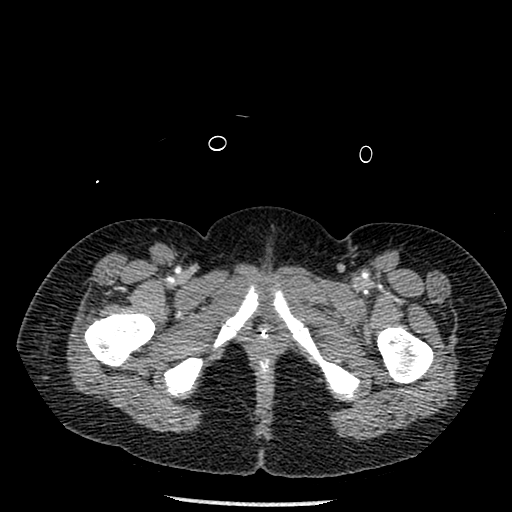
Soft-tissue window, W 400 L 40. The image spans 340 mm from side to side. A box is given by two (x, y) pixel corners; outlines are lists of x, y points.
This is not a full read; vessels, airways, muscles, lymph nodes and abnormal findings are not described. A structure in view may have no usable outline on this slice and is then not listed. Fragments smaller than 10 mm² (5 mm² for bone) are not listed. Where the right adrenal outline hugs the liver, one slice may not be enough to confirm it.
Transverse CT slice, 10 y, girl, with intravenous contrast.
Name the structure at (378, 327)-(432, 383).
Left proximal femur.
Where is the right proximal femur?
Outline (124, 314) (147, 316) (153, 323) (154, 331) (151, 337) (132, 350) (120, 365) (108, 365) (99, 360) (91, 351) (85, 334) (96, 321) (109, 316).
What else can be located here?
Rectum: (257, 355)-(270, 379)
Other bones: (164, 358)-(201, 395); outline (252, 288) (257, 295) (257, 305) (255, 309) (232, 337) (219, 345) (216, 345) (215, 342) (222, 327) (230, 318) (237, 313) (246, 299) (246, 296) (250, 289); outline (278, 292) (281, 293) (292, 316) (307, 329) (309, 336) (321, 358) (339, 366) (359, 381) (352, 392) (351, 397) (345, 397) (344, 394) (338, 393) (332, 389) (319, 362) (294, 338) (274, 305) (274, 300)
Skin surface: outline (258, 206) (274, 206) (300, 213) (335, 236) (378, 222) (424, 226) (463, 247) (496, 285) (503, 299) (503, 318) (485, 368) (451, 420) (411, 457) (370, 471) (312, 479) (288, 479) (263, 472) (234, 476) (184, 471) (143, 461) (121, 449) (78, 435) (61, 421) (40, 393) (20, 354) (18, 333) (38, 287) (74, 244) (103, 226) (123, 220) (159, 218) (204, 230) (228, 214)